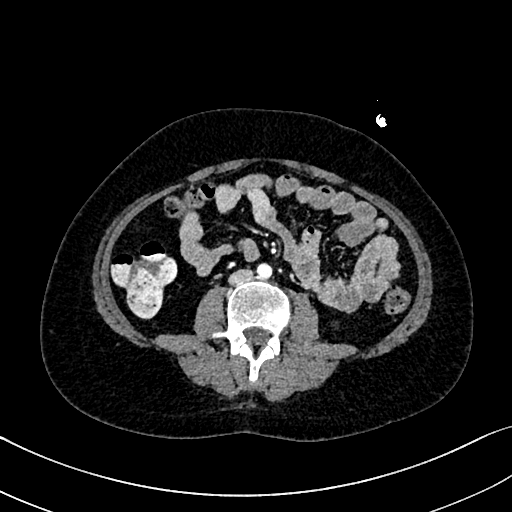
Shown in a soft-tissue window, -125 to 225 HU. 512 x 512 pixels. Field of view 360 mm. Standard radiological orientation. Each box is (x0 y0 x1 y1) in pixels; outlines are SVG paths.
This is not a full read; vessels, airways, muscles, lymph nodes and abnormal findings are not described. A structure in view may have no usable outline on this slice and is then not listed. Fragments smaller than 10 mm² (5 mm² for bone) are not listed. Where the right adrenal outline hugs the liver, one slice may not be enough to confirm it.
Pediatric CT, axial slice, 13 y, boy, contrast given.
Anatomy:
Large bowel: outline M149 239H156L162 243L165 252L176 263L177 274L164 286L162 303L156 315L146 319L139 317L130 309L126 290L118 287L112 281L109 268L114 255L120 252H128L137 260L140 257L139 245Z; outline M200 182H211L217 187L216 193L211 198L205 201L202 205L198 207H188L173 217L168 216L162 210V203L165 198L174 194L182 198L191 185Z; (384 284 411 314)
Small bowel: outline M190 210L194 211L201 224L202 234L199 241L203 246L208 249H213L225 243L235 244L242 238L247 237L257 246L260 254L259 257L249 262L245 259L243 251H231L223 254L207 275L200 276L197 270L186 261L181 253L180 229L184 217Z; outline M287 172L307 187L317 188L326 184L338 193L344 191L357 201H366L376 209L379 218L387 220L388 226L383 233L398 243L395 258L400 265L399 276L390 280L389 287L376 303L363 300L357 310L347 313L320 301L318 294L311 288L306 289L290 263L283 259L284 242L280 235L254 220L252 201L245 193L231 209L218 212L215 197L219 184L226 182L234 186L249 174H264L276 179Z with a hole M263 185L273 186L281 198L294 191L303 204L317 209L330 207L335 214L351 213L354 219L336 229L339 238L350 247L376 230L379 233L364 246L347 281L336 275H329L323 282L320 280L318 250L321 231L308 224L303 229L301 241L296 242L275 217V209L261 189Z
Bone: outline M248 282H263L280 290L287 298L289 312L287 323L277 335L279 352L261 363L254 380L250 379V361L238 353H232L230 340L226 336L215 335L227 331L229 298L238 286Z with a hole M251 325H260L274 334L256 360L251 356V351L242 333L244 328Z
Body surface (skin): outline M224 108L303 112L357 130L388 150L439 208L455 235L467 269L473 302V332L461 375L449 392L432 407L410 419L370 433L327 441H289L253 433L171 439L134 433L98 421L71 405L55 387L42 358L40 318L52 265L72 220L101 182L155 132L186 116Z